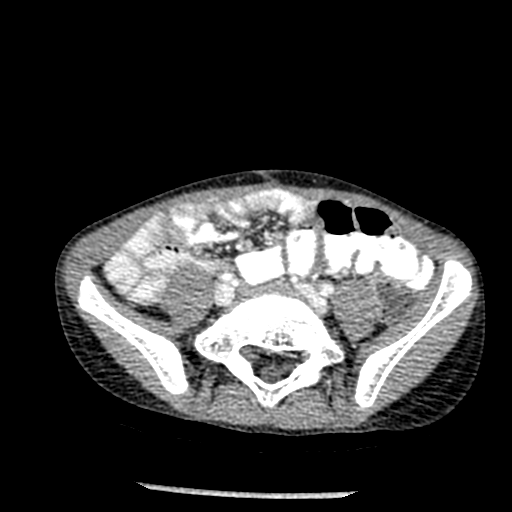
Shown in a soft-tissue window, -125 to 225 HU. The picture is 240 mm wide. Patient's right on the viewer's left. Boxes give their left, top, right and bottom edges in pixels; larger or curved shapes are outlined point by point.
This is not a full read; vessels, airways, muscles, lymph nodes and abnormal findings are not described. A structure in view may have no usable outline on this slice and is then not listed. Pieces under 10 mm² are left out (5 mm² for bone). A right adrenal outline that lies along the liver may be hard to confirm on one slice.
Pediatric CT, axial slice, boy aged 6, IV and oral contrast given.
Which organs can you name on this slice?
Small intestine and large intestine.
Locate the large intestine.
Outline (324, 198) (336, 198) (389, 212) (401, 232) (435, 262) (429, 285) (419, 290) (379, 270) (364, 274) (348, 269) (324, 276) (283, 275) (257, 285) (247, 283) (236, 265) (235, 256) (273, 246) (285, 240) (293, 229) (314, 225) (318, 220) (314, 207); left=373, top=276, right=418, bottom=324.
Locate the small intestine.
Outline (270, 187) (289, 188) (314, 199) (316, 218) (293, 224) (278, 213) (265, 213) (239, 230) (230, 241) (209, 243) (189, 250) (194, 254) (225, 260) (237, 272) (210, 272) (195, 263) (185, 263) (172, 273) (161, 299) (154, 305) (130, 301) (107, 281) (103, 270) (105, 261) (130, 234) (161, 209) (181, 200) (237, 196).
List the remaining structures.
Bones: outline (86, 276) (89, 277) (103, 299) (120, 315) (144, 329) (162, 336) (174, 345) (180, 355) (187, 383) (183, 392) (175, 394) (166, 389) (151, 364) (134, 345) (105, 322) (80, 307) (78, 301) (80, 285); outline (264, 294) (304, 303) (342, 352) (339, 361) (331, 361) (321, 367) (315, 382) (289, 392) (272, 406) (261, 403) (250, 387) (224, 363) (206, 357) (195, 345) (197, 336) (223, 315) with a hole (245, 344) (260, 345) (274, 352) (307, 349) (311, 356) (287, 378) (267, 384) (253, 374) (249, 363) (238, 353); outline (448, 260) (460, 263) (468, 271) (471, 278) (469, 294) (413, 343) (388, 373) (372, 404) (362, 407) (355, 398) (362, 366) (370, 355) (405, 336) (424, 317) (438, 292) (444, 265)
Skin surface: outline (256, 169) (304, 170) (344, 180) (443, 226) (468, 246) (483, 279) (485, 342) (470, 389) (447, 415) (425, 427) (401, 432) (303, 437) (244, 433) (136, 407) (104, 390) (82, 369) (64, 337) (54, 293) (56, 266) (68, 241) (93, 222) (172, 188) (225, 173)